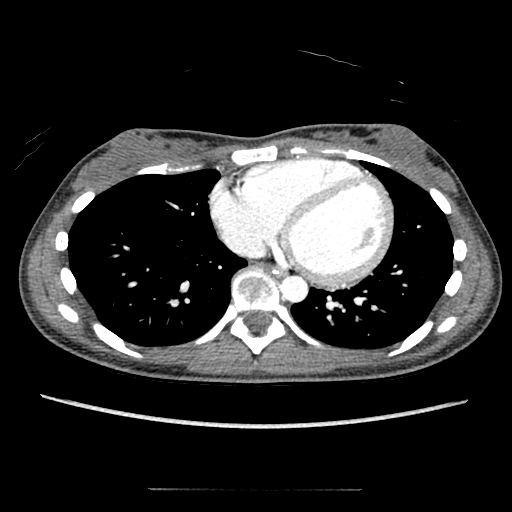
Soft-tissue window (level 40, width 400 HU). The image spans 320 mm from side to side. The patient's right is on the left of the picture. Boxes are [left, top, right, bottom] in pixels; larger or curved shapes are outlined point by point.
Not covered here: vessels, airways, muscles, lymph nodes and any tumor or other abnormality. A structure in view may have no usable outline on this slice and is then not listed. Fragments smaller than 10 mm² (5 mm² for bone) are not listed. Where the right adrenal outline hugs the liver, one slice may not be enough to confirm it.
Axial CT, 15 y, female, with intravenous and oral contrast.
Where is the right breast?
Outline 131,129 197,131 215,139 219,145 207,151 155,155 122,164 70,195 72,181 83,159 101,145.
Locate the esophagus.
At [268, 265, 286, 280].
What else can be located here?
- Right lung: outline 204,166 211,166 220,173 209,197 210,214 217,233 247,264 233,277 230,303 208,331 175,347 137,347 101,324 82,303 76,280 66,262 68,228 75,215 100,191 120,179
- Heart: outline 297,157 326,157 351,162 371,173 390,198 393,219 385,254 375,268 354,283 337,288 319,288 275,253 262,257 236,254 224,244 212,223 210,194 221,178 257,164
- Spinal canal: outline 255,308 264,310 268,313 270,317 267,326 260,331 251,330 246,325 245,322 246,313
- Left lung: outline 366,163 387,168 426,192 443,213 453,241 451,273 425,318 403,338 378,346 357,341 326,341 309,333 292,314 292,307 303,302 312,289 322,290 326,293 323,305 325,319 333,327 332,313 336,310 343,314 346,312 344,304 334,297 335,293 350,290 373,276 388,252 394,235 394,203 385,185 365,166 with a hole 395,263 404,271 399,276 389,274 with a hole 355,295 369,298 361,306 356,306 352,301 with a hole 371,303 386,312 372,312 369,309
- Left breast: outline 346,124 393,124 410,130 451,168 461,184 463,198 454,199 417,168 393,155 359,145 304,136 320,128
- Bones: [56, 232, 67, 249]; [59, 304, 77, 321]; outline 64,268 66,268 71,273 75,280 75,288 72,292 69,292 62,283 60,273; [72, 192, 93, 211]; outline 96,324 104,327 116,335 128,349 136,352 138,356 129,355 119,351 106,343 96,333 94,329 94,326; [142, 164, 166, 173]; outline 257,270 265,277 252,275 243,278 237,286 238,291 244,294 249,302 254,301 264,291 270,301 278,309 286,312 294,324 315,341 315,344 300,337 280,318 275,309 245,309 239,311 236,315 241,319 248,334 256,338 264,336 275,319 283,326 283,334 273,339 258,353 252,351 241,338 232,333 231,328 234,321 232,319 213,338 200,343 198,342 200,338 220,321 228,308 233,304 232,291 234,281 246,272; outline 268,146 274,146 277,150 275,158 272,160 253,161 245,164 239,164 232,158 232,155 237,150 251,150 257,148 264,148; [292, 148, 304, 153]; [326, 150, 332, 152]; outline 349,150 354,150 378,158 384,161 386,165 382,165 364,159 350,158 345,154; outline 427,322 431,323 431,327 428,332 417,343 404,351 392,354 401,346 402,343 411,334; [430, 189, 450, 212]; [438, 318, 455, 331]; outline 456,271 458,271 461,274 461,282 458,289 451,295 446,291 446,284 450,277; [454, 240, 466, 259]
- Skin surface: outline 329,123 403,126 435,150 460,180 489,233 501,268 501,294 495,313 466,348 425,371 381,381 324,385 205,385 143,379 92,365 52,343 34,325 22,302 18,283 24,244 62,180 94,149 135,128 260,136 298,126